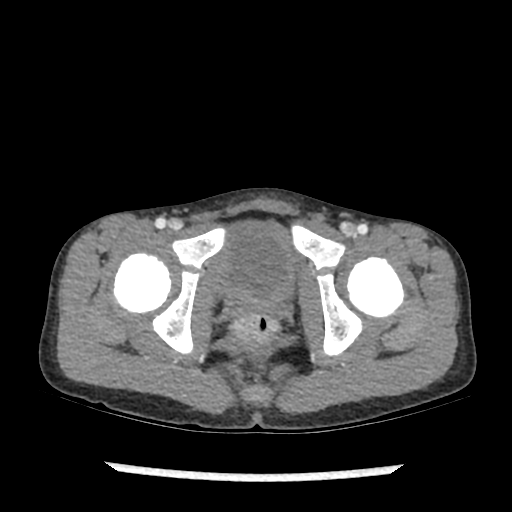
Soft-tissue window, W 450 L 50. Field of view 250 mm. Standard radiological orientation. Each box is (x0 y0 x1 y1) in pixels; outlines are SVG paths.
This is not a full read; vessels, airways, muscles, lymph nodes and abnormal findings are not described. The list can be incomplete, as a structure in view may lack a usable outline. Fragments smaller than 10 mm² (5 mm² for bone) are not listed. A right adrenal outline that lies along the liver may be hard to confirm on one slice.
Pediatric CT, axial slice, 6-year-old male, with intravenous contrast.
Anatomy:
| Organ or tissue | Where |
|---|---|
| Right femoral head | outline M134 254H147L157 259L167 269L170 281L167 295L162 304L145 312L132 311L122 306L116 297L114 289L119 267L127 258Z |
| Urinary bladder | outline M241 221L276 223L287 232L293 251L294 277L290 290L282 297L266 303H255L230 292L221 284L217 264L226 234L232 224Z |
| Rectum | (228 313 279 360) |
| Left proximal femur | outline M366 258L384 259L393 269L400 282L402 290L401 304L386 316L377 317L362 311L353 304L349 297L348 278L350 273L358 262Z |
| Other bones | outline M184 271L199 275L196 282L190 317V331L193 345L191 351L188 353L179 352L170 346L154 330L152 324L155 317L163 312L179 296L181 291L182 272Z; outline M216 228H222L224 230L222 246L213 255L205 259L199 268L191 264H183L179 260L177 254L172 247L175 241L192 238Z; outline M296 225L304 227L323 238L329 239L342 245L344 247V250L338 262L334 266H323L317 269L313 261L300 252L294 245L292 228Z; outline M326 274L332 275L337 296L346 307L360 319L362 327L354 340L336 355H329L325 353L323 349L325 323L317 277Z |
| Outer skin contour | outline M247 188L288 190L339 206L414 222L443 237L458 254L468 281L475 346V367L469 381L455 393L423 405L318 431H212L160 423L113 411L53 387L40 365V338L54 264L70 237L90 222L109 214L180 204Z |